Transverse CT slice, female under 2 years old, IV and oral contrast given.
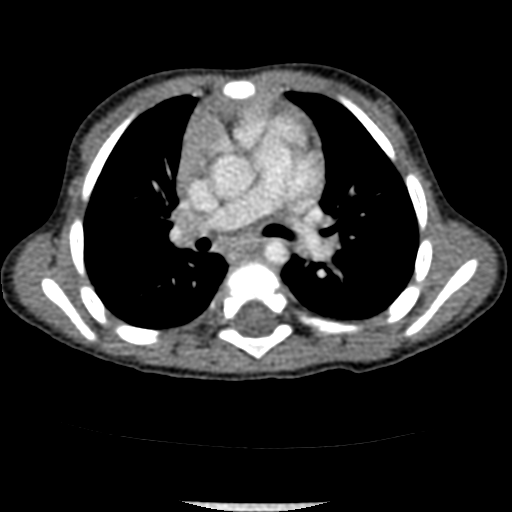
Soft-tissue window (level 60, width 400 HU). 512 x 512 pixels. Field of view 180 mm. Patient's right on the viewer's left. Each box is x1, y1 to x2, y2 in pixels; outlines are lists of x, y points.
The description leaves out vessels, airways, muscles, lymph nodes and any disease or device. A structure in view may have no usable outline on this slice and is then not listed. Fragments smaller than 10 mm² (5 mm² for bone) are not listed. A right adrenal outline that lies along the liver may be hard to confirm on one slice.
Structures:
Right lung: outline [182, 96, 193, 98, 195, 103, 181, 134, 174, 171, 168, 159, 163, 158, 163, 169, 173, 185, 176, 201, 172, 203, 162, 183, 152, 177, 149, 183, 163, 202, 157, 216, 170, 224, 167, 239, 175, 249, 215, 254, 222, 258, 226, 268, 206, 306, 192, 318, 156, 327, 137, 325, 117, 315, 99, 295, 86, 265, 84, 222, 96, 183, 124, 133, 147, 111]; about 22.8 cm² on this slice
Heart: outline [282, 112, 304, 117, 319, 138, 324, 177, 316, 203, 303, 215, 271, 229, 239, 233, 209, 227, 195, 212, 188, 195, 202, 150, 214, 136, 237, 122]; about 16.1 cm² on this slice
Thymus: x1=193 y1=95 x2=276 y2=119; about 1.6 cm² on this slice
Esophagus: x1=236 y1=240 x2=258 y2=259
Spinal canal: x1=237 y1=305 x2=274 y2=336
Left lung: outline [292, 92, 323, 96, 350, 113, 385, 155, 411, 203, 417, 232, 413, 268, 396, 296, 370, 315, 309, 307, 282, 276, 287, 264, 296, 258, 310, 273, 310, 286, 330, 276, 341, 284, 346, 279, 346, 274, 334, 260, 344, 247, 340, 230, 333, 229, 342, 214, 326, 211, 321, 203, 328, 184, 322, 136, 311, 115, 289, 97] with a hole [352, 182, 366, 196, 354, 202, 342, 202, 341, 198]; about 19.1 cm² on this slice
Skeleton: outline [45, 278, 52, 280, 59, 287, 81, 320, 93, 333, 94, 337, 92, 339, 88, 339, 80, 331, 70, 317, 46, 295, 42, 288, 42, 281]; x1=69 y1=222 x2=83 y2=273; x1=81 y1=287 x2=105 y2=322; outline [128, 119, 129, 122, 107, 155, 89, 193, 85, 197, 82, 193, 83, 185, 94, 159, 111, 134]; x1=117 y1=326 x2=155 y2=344; outline [281, 325, 287, 325, 291, 331, 290, 333, 282, 340, 270, 347, 259, 357, 256, 357, 241, 347, 220, 337, 220, 333, 222, 331, 232, 329, 242, 337, 268, 337, 274, 332, 278, 326]; x1=224 y1=81 x2=254 y2=98; outline [254, 264, 258, 264, 274, 274, 279, 284, 274, 290, 274, 293, 282, 295, 285, 300, 284, 306, 279, 312, 276, 312, 261, 299, 254, 297, 244, 302, 231, 317, 227, 317, 224, 313, 224, 300, 230, 295, 231, 290, 228, 285, 230, 276, 240, 268]; x1=304 y1=318 x2=350 y2=331; outline [343, 99, 348, 100, 361, 110, 382, 132, 391, 144, 393, 150, 392, 156, 390, 156, 381, 147, 363, 123, 344, 104, 342, 101]; x1=389 y1=287 x2=418 y2=321; x1=406 y1=176 x2=427 y2=226; outline [470, 260, 475, 260, 476, 265, 469, 279, 444, 300, 420, 329, 409, 335, 406, 332, 407, 330, 430, 308, 451, 277, 465, 263]; x1=415 y1=241 x2=431 y2=280
Outer skin contour: outline [293, 62, 343, 70, 386, 94, 413, 127, 450, 202, 510, 256, 510, 283, 476, 320, 429, 349, 376, 369, 330, 371, 284, 379, 224, 381, 149, 373, 100, 359, 47, 335, 1, 302, 1, 256, 31, 232, 51, 210, 72, 140, 83, 121, 101, 102, 136, 80, 169, 70]